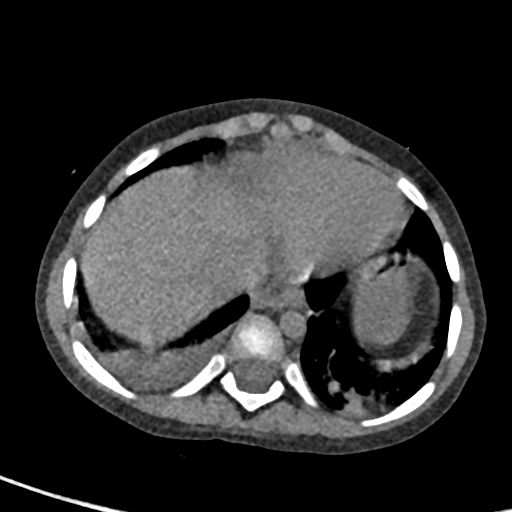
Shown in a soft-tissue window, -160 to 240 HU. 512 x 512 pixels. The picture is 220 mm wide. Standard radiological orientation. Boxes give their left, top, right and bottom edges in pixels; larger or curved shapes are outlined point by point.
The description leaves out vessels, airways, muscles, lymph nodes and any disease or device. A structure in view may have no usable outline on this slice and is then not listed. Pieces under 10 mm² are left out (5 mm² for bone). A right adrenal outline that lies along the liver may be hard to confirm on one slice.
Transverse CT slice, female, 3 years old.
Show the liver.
Outline (183, 166) (209, 168) (228, 176) (235, 183) (258, 218) (267, 247) (267, 267) (251, 284) (220, 301) (174, 335) (158, 341) (137, 340) (112, 328) (99, 317) (82, 271) (82, 258) (99, 219) (119, 196) (153, 174).
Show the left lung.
Outline (327, 312) (331, 315) (333, 321) (333, 335) (335, 341) (330, 336) (325, 336) (329, 343) (329, 350) (325, 355) (325, 370) (321, 374) (320, 378) (324, 386) (323, 391) (332, 400) (338, 402) (337, 406) (329, 405) (312, 388) (304, 372) (301, 359) (302, 349) (308, 335) (309, 320) (312, 317) (318, 320); left=307, top=279, right=339, bottom=308; outline (339, 351) (345, 353) (349, 363) (354, 369) (359, 370) (364, 376) (366, 376) (369, 379) (371, 384) (366, 392) (360, 392) (352, 383) (344, 384) (335, 377) (332, 372) (331, 362); outline (443, 335) (444, 343) (436, 365) (430, 365) (426, 368) (425, 371) (429, 375) (428, 377) (413, 393) (408, 397) (405, 397) (402, 392) (402, 384) (396, 383) (392, 386) (390, 382) (394, 378) (397, 378) (410, 369) (417, 366) (427, 356) (430, 356) (432, 354) (431, 352) (438, 347) (437, 342); outline (417, 211) (423, 213) (427, 217) (439, 239) (441, 252) (443, 255) (443, 262) (445, 264) (445, 269) (448, 276) (448, 283) (445, 286) (441, 284) (438, 273) (428, 258) (417, 249) (411, 247) (406, 241) (406, 228).
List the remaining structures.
Right lung: outline (202, 140) (216, 140) (219, 142) (219, 144) (210, 149) (205, 149) (196, 159) (184, 161) (181, 163) (172, 163) (170, 165) (158, 167) (156, 169) (148, 171) (135, 180) (131, 180) (134, 176) (145, 170) (152, 163) (161, 158) (165, 154) (185, 144) (199, 142)
Spinal canal: left=235, top=358, right=272, bottom=391
Heart: outline (275, 148) (328, 152) (383, 173) (404, 198) (406, 218) (403, 227) (385, 246) (326, 273) (297, 276) (280, 271) (260, 216) (237, 177) (240, 155)
Esophagus: left=277, top=285, right=303, bottom=307
Stomach: outline (392, 253) (404, 253) (408, 256) (408, 273) (413, 291) (411, 320) (405, 331) (393, 342) (385, 345) (367, 343) (359, 339) (354, 326) (356, 286) (370, 259)
Spleen: outline (424, 340) (426, 340) (429, 343) (429, 347) (426, 352) (413, 363) (391, 370) (381, 370) (376, 365) (375, 362) (377, 359) (399, 359) (409, 355)
Skeleton: left=62, top=260, right=75, bottom=305; outline (75, 342) (81, 344) (97, 363) (125, 390) (129, 392) (131, 396) (129, 397) (115, 391) (97, 380) (89, 373) (76, 357) (73, 347); left=84, top=197, right=103, bottom=226; left=126, top=150, right=157, bottom=173; outline (216, 356) (220, 356) (223, 359) (223, 365) (206, 383) (196, 391) (188, 395) (175, 395) (175, 393) (178, 390) (193, 380); outline (228, 373) (232, 375) (237, 389) (249, 394) (264, 394) (270, 389) (275, 382) (279, 382) (283, 388) (279, 395) (274, 399) (263, 403) (254, 409) (247, 409) (225, 388) (222, 383) (223, 377); left=242, top=329, right=264, bottom=351; left=286, top=364, right=313, bottom=403; outline (427, 384) (432, 384) (433, 386) (431, 393) (422, 403) (411, 411) (394, 419) (381, 423) (373, 425) (364, 424) (364, 422) (368, 420) (374, 420) (389, 414); left=398, top=179, right=426, bottom=208; left=444, top=243, right=459, bottom=280; left=448, top=306, right=461, bottom=354
Outer skin contour: outline (244, 98) (273, 98) (312, 104) (376, 130) (418, 158) (440, 183) (457, 211) (483, 293) (483, 342) (475, 365) (454, 402) (435, 422) (405, 441) (363, 453) (318, 455) (280, 452) (223, 441) (159, 437) (130, 425) (87, 398) (65, 377) (47, 349) (36, 316) (38, 271) (48, 240) (84, 178) (118, 143) (148, 122) (179, 110)